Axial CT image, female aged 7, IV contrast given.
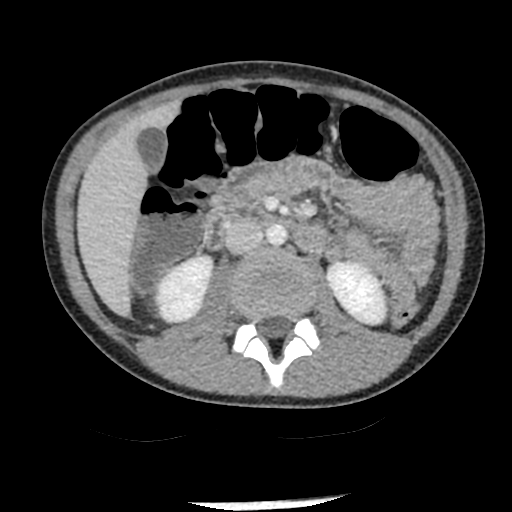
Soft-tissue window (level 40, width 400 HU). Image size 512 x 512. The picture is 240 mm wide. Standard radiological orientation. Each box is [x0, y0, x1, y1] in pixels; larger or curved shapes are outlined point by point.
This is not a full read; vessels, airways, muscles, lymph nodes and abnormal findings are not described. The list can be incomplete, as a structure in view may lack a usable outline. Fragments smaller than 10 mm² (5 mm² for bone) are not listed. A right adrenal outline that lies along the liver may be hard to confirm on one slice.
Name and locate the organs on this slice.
- Liver: outline 176,98 175,111 164,124 141,125 133,135 133,148 147,175 137,201 126,267 132,313 129,320 104,302 86,271 76,235 78,193 88,165 111,136 139,114
- Large intestine: outline 262,82 310,90 330,100 333,111 323,126 323,146 312,156 298,155 282,162 255,162 235,167 205,210 204,233 199,249 168,268 150,295 141,297 132,287 128,272 142,195 150,175 161,170 166,157 168,137 165,126 178,112 180,101 186,96 228,85 255,88; outline 354,103 368,106 394,119 417,138 421,145 421,154 415,167 386,183 363,180 348,168 340,153 336,120 343,107; [389, 294, 421, 331]
- Gallbladder: [135, 125, 166, 172]
- Right kidney: outline 199,254 209,256 213,263 199,309 191,318 185,321 165,321 159,315 156,306 155,294 159,283 170,272
- Duodenum: outline 234,202 254,204 283,219 317,222 327,232 327,244 320,254 308,253 298,247 290,231 282,223 274,222 262,226 249,219 226,219 223,223 222,248 218,251 208,251 206,248 208,211 215,206
- Small intestine: outline 297,157 320,160 332,166 343,178 369,184 389,184 407,172 423,173 435,182 441,213 439,242 432,275 419,296 388,293 373,269 360,259 324,260 330,231 348,226 352,219 334,198 323,191 311,188 283,201 271,195 255,202 236,200 211,206 214,195 235,168 259,163 282,164
- Spinal canal: [258, 314, 291, 339]
- Left kidney: outline 345,259 357,260 365,264 380,282 388,305 387,319 381,325 373,327 356,320 340,305 332,292 327,278 327,268 331,263
- Skeleton: outline 303,319 307,319 313,326 319,343 315,348 309,348 311,351 310,355 299,356 290,362 284,369 281,383 278,386 272,384 269,374 258,360 244,356 242,352 234,349 238,329 243,325 252,324 256,334 250,339 258,338 265,346 269,360 273,364 279,364 284,358 286,346 295,337 299,337 294,332 294,329 296,324
- Outer skin contour: outline 248,60 326,68 389,92 417,110 449,139 475,180 482,205 485,239 481,274 469,307 450,337 423,366 400,383 370,398 333,407 294,409 223,405 175,395 139,379 106,356 74,322 52,285 42,241 43,199 54,163 76,129 103,107 156,80 201,66